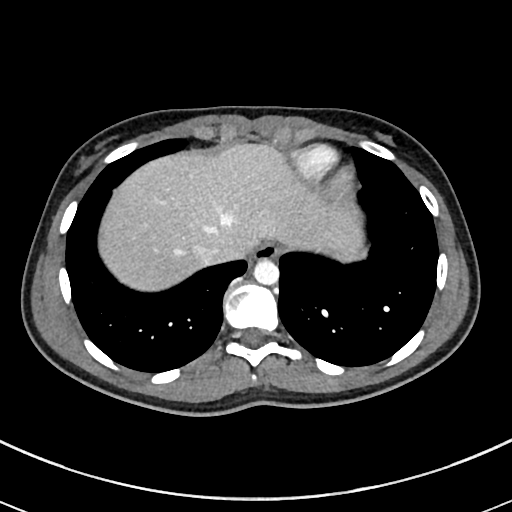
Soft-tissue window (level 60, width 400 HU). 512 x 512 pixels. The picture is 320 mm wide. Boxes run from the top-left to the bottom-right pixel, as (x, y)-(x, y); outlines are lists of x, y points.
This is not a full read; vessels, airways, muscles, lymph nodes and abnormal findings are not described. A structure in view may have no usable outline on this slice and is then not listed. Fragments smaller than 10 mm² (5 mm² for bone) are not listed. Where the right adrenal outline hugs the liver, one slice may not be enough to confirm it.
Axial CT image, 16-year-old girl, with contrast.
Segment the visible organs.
- Right lung: outline (165, 140) (179, 140) (183, 144) (174, 151) (138, 165) (110, 191) (95, 232) (95, 251) (103, 268) (128, 290) (139, 294) (158, 294) (175, 288) (206, 268) (240, 260) (246, 267) (223, 292) (221, 324) (210, 345) (178, 367) (142, 371) (114, 360) (86, 332) (72, 299) (66, 267) (66, 240) (78, 206) (100, 173) (109, 164)
- Right breast: outline (116, 133) (120, 133) (121, 136) (114, 146) (93, 166) (80, 175) (73, 178) (71, 175) (75, 164) (97, 142) (107, 136)
- Liver: outline (248, 144) (276, 149) (295, 179) (329, 205) (341, 207) (353, 197) (364, 215) (366, 256) (345, 263) (320, 251) (293, 250) (277, 240) (262, 239) (246, 255) (203, 265) (163, 289) (140, 290) (121, 282) (104, 263) (98, 240) (104, 211) (123, 181) (144, 164) (163, 156) (191, 154) (215, 157) (232, 146)
- Spinal canal: outline (247, 328) (257, 328) (263, 331) (264, 342) (262, 345) (257, 348) (249, 348) (242, 344) (242, 335) (244, 330)
- Esophagus: outline (264, 243) (274, 244) (277, 247) (277, 253) (273, 257) (265, 257) (259, 260) (255, 260) (252, 255) (253, 249) (258, 245)
- Left lung: outline (355, 148) (388, 160) (416, 190) (433, 222) (437, 264) (433, 296) (414, 334) (383, 359) (366, 365) (340, 365) (310, 352) (282, 322) (278, 311) (280, 259) (285, 254) (302, 253) (347, 266) (364, 262) (369, 257) (373, 240) (370, 217) (359, 197) (363, 186) (352, 155) with a hole (323, 307) (329, 314) (326, 318) (320, 313)
- Heart: outline (324, 140) (342, 148) (348, 154) (355, 169) (353, 192) (341, 205) (328, 202) (306, 187) (295, 176) (287, 162) (287, 154) (291, 150)
- Left breast: (375, 132)-(396, 147)
- Bones: outline (62, 268) (65, 270) (69, 280) (70, 298) (68, 302) (66, 302) (63, 298) (59, 285) (59, 271); outline (72, 202) (76, 203) (75, 213) (68, 228) (62, 233) (60, 231) (61, 220) (67, 207); outline (85, 340) (91, 342) (105, 354) (117, 369) (108, 367) (94, 358) (87, 350) (84, 343); outline (130, 143) (135, 143) (136, 145) (129, 153) (112, 161) (105, 161) (107, 156) (114, 150); outline (175, 369) (179, 370) (179, 375) (170, 382) (158, 384) (152, 381) (152, 378) (156, 374); outline (248, 284) (265, 288) (273, 296) (276, 306) (277, 324) (272, 330) (256, 326) (238, 328) (234, 327) (227, 319) (225, 306) (229, 296) (239, 287); outline (270, 342) (275, 342) (279, 346) (284, 348) (297, 350) (301, 356) (299, 358) (293, 359) (287, 355) (271, 352) (263, 357) (254, 366) (244, 357) (229, 353) (226, 350) (226, 347) (231, 343) (236, 343) (246, 348) (256, 350); outline (316, 359) (320, 359) (330, 364) (338, 366) (342, 368) (343, 371) (340, 374) (335, 375) (327, 374) (317, 366); outline (363, 142) (371, 142) (385, 148) (393, 155) (393, 158) (390, 159) (382, 157) (365, 149) (362, 146); outline (420, 331) (423, 332) (423, 337) (417, 347) (403, 359) (391, 365) (388, 365) (387, 364) (392, 359) (394, 354); outline (421, 186) (424, 186) (435, 198) (438, 206) (437, 215) (434, 215) (425, 204) (420, 194); outline (441, 254) (444, 254) (447, 260) (447, 273) (445, 283) (443, 287) (440, 289) (437, 284) (437, 268) (438, 259)
- Skin surface: outline (214, 106) (354, 110) (400, 128) (435, 159) (459, 202) (480, 277) (479, 306) (473, 325) (446, 359) (408, 383) (351, 403) (314, 408) (260, 405) (206, 417) (167, 413) (116, 399) (84, 385) (46, 359) (24, 326) (20, 293) (28, 252) (61, 169) (86, 141) (122, 120) (157, 110)